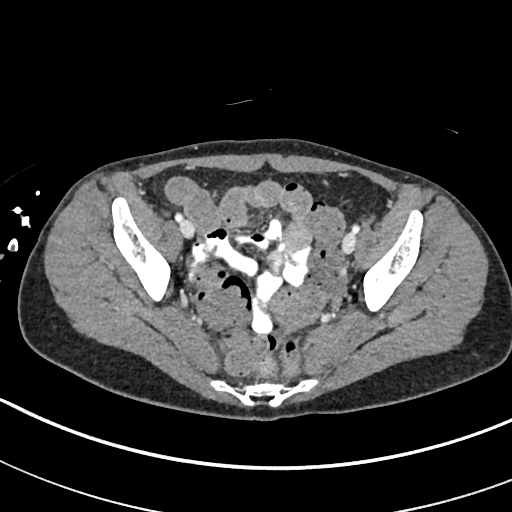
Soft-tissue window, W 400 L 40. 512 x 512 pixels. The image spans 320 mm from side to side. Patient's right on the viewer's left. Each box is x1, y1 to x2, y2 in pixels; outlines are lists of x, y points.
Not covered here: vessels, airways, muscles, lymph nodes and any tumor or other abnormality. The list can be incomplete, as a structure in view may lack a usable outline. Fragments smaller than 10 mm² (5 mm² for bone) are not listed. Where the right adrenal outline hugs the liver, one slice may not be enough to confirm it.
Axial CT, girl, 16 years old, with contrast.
Outlined structures:
| Label | Position |
|---|---|
| Small intestine | outline [175, 176, 192, 178, 209, 191, 216, 206, 229, 188, 257, 185, 267, 179, 282, 186, 295, 181, 310, 193, 313, 199, 301, 221, 312, 235, 305, 276, 300, 285, 283, 283, 271, 295, 269, 312, 273, 328, 268, 332, 260, 334, 253, 331, 252, 288, 244, 276, 222, 260, 202, 261, 195, 268, 191, 282, 188, 281, 187, 267, 197, 230, 193, 221, 183, 213, 182, 206, 170, 202, 165, 196, 164, 185]; 48.1 cm² |
| Large intestine | outline [315, 200, 335, 206, 345, 219, 340, 247, 342, 259, 331, 299, 315, 321, 282, 339, 277, 353, 277, 378, 233, 376, 224, 368, 218, 335, 194, 307, 196, 270, 205, 262, 216, 261, 240, 276, 251, 293, 251, 331, 258, 335, 270, 334, 276, 328, 270, 307, 272, 296, 284, 285, 297, 289, 305, 280, 315, 237, 303, 222]; 43.2 cm² |
| Rectum | outline [290, 335, 295, 336, 299, 340, 301, 367, 300, 373, 295, 379, 288, 382, 284, 382, 282, 381, 280, 376, 279, 353, 282, 344]; 3.5 cm² |
| Bones | outline [118, 197, 122, 197, 126, 201, 138, 229, 169, 266, 169, 279, 164, 294, 159, 300, 155, 300, 149, 295, 137, 273, 116, 245, 113, 233, 112, 204]; outline [305, 380, 315, 380, 316, 383, 307, 391, 298, 391, 289, 395, 276, 406, 272, 406, 269, 403, 275, 397, 273, 395, 262, 395, 258, 397, 256, 395, 251, 394, 248, 397, 253, 402, 253, 404, 248, 405, 245, 404, 234, 394, 228, 391, 217, 390, 211, 384, 213, 381, 221, 381, 237, 393, 244, 395, 246, 392, 245, 388, 247, 386, 268, 383, 280, 384, 284, 388, 291, 389]; outline [413, 210, 417, 210, 422, 216, 419, 248, 415, 262, 384, 304, 377, 310, 372, 311, 365, 301, 364, 276, 397, 241] |
| Skin surface | outline [254, 138, 295, 138, 344, 150, 426, 178, 454, 196, 485, 231, 510, 272, 510, 358, 466, 383, 398, 405, 339, 415, 308, 414, 275, 421, 239, 421, 174, 411, 115, 395, 53, 365, 26, 342, 18, 321, 18, 291, 26, 261, 42, 227, 81, 178, 105, 164, 132, 156, 212, 140, 247, 141] |